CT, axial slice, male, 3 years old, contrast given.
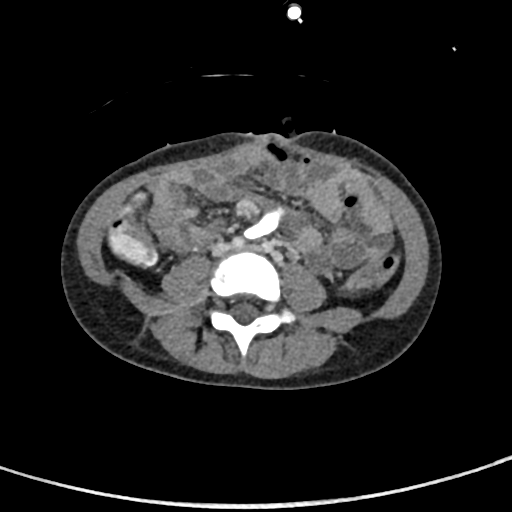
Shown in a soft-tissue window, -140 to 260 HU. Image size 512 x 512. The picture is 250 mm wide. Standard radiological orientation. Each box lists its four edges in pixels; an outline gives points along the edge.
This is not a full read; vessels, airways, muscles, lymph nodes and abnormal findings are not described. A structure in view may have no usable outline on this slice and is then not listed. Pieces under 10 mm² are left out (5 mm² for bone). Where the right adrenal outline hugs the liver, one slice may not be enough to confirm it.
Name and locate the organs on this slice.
The small intestine is at outline (255, 143) (279, 163) (290, 157) (284, 146) (292, 145) (307, 154) (342, 162) (369, 178) (383, 194) (391, 211) (395, 234) (392, 248) (359, 267) (336, 269) (331, 277) (327, 277) (305, 263) (301, 249) (282, 228) (252, 239) (246, 237) (243, 231) (261, 219) (266, 207) (263, 203) (250, 199) (215, 201) (192, 187) (188, 195) (200, 207) (192, 221) (201, 225) (222, 217) (226, 224) (203, 244) (186, 251) (175, 252) (164, 246) (148, 221) (152, 195) (147, 183) (164, 172) (223, 158). The large intestine is at outline (139, 187) (146, 188) (149, 193) (150, 200) (146, 220) (153, 247) (157, 254) (157, 260) (146, 267) (128, 263) (115, 256) (106, 240) (108, 226) (116, 210) (126, 196); left=263, top=141, right=289, bottom=162; outline (395, 251) (398, 251) (400, 253) (399, 264) (390, 278) (384, 283) (378, 287) (364, 291) (347, 292) (342, 290) (341, 288) (344, 282) (355, 271); left=343, top=194, right=359, bottom=207. The skeleton is at left=212, top=252, right=279, bottom=300; outline (217, 312) (229, 315) (236, 322) (243, 326) (250, 324) (257, 318) (268, 315) (281, 316) (288, 313) (291, 315) (292, 318) (289, 321) (281, 322) (271, 331) (256, 333) (251, 338) (246, 350) (242, 352) (231, 332) (224, 329) (218, 329) (213, 325) (212, 316) (214, 313). Outer skin contour: outline (309, 130) (340, 134) (378, 152) (413, 185) (435, 223) (441, 247) (441, 277) (435, 302) (415, 340) (396, 359) (362, 377) (334, 385) (307, 389) (228, 387) (186, 381) (129, 363) (107, 351) (82, 328) (64, 293) (60, 255) (76, 209) (101, 180) (149, 152) (186, 140) (224, 132) (276, 133) (283, 138) (296, 138).